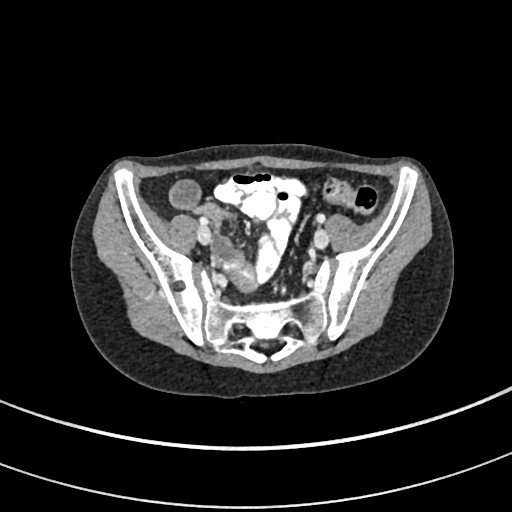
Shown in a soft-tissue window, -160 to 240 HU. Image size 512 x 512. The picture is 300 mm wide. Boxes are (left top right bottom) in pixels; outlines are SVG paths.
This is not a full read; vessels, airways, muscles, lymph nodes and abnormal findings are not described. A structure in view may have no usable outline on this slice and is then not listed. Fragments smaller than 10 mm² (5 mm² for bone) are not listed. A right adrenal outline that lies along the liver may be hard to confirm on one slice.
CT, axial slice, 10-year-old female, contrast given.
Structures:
| Structure | Location |
|---|---|
| Small bowel | outline M259 172L297 178L309 194L301 199V208L274 272L258 288L243 293L217 267L210 247L209 219L204 214L194 215L190 210L172 207L168 194L177 181L188 178L201 188L200 205L215 202L213 189L217 184L225 182L234 173Z |
| Large bowel | (311 182 320 189); outline M329 177L343 180L349 183L354 191L359 185L366 184L372 186L378 192L377 206L372 212L365 216L359 212L354 214V211L350 207L344 205H335L327 202L323 198L322 192L324 183Z |
| Bone | outline M121 169L131 172L138 205L158 239L191 262V278L202 303L199 324L203 341L201 345L191 340L183 330L153 266L129 230L114 177Z; outline M325 261L329 266V275L321 295L325 300L326 323L308 344L298 346L278 360L271 358L287 344L285 337L291 338L294 345L302 340L304 332L298 319L286 321L275 337L259 338L245 321H234L226 331L224 342L219 344L217 349L213 343L206 340L208 301L202 284V271L209 280L215 302L243 307L289 302L312 293L315 290L314 283L318 272Z; outline M244 338L253 339L248 347L256 353L265 356L266 358L264 361L259 363L238 353L221 351L223 349H235L243 351L245 349V343L241 340Z; outline M403 167L417 174L407 211L394 236L369 269L364 279V286L359 291L344 329L336 338L331 339L328 328L332 317L328 300L339 266L336 257L341 253L364 247L379 231L390 212Z |
| Body surface (skin) | outline M281 142L310 144L367 157L403 156L418 162L428 172L445 208L453 240V284L437 332L402 369L376 381L330 393L217 399L164 393L129 379L101 354L88 336L72 288L70 250L74 229L96 181L114 161L127 156L157 157L222 144L272 145Z |